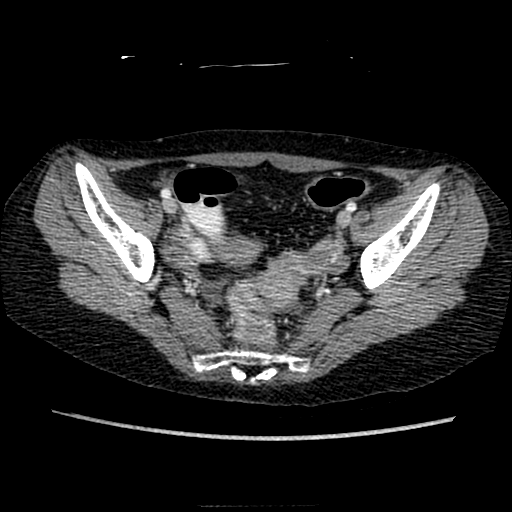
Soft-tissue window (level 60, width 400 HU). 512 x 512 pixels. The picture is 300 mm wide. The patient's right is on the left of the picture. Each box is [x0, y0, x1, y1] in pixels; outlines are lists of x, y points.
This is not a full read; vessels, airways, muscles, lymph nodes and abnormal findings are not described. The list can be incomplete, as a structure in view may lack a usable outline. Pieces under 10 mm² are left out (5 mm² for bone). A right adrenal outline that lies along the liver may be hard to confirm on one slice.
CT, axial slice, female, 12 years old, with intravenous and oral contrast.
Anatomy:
| Organ or tissue | Where |
|---|---|
| Small intestine | outline 190,164 224,168 235,173 240,180 236,190 219,198 225,227 223,234 213,245 213,260 209,263 199,261 186,243 176,203 162,179 166,169 |
| Large intestine | [214, 233, 263, 266]; outline 244,278 249,278 251,280 253,287 261,300 272,306 288,306 291,308 291,311 288,313 280,312 270,316 253,311 243,311 236,314 232,313 226,304 226,290 233,282; outline 337,233 341,233 343,236 346,244 343,253 350,258 348,267 341,273 329,275 324,278 308,277 298,273 273,269 267,265 269,258 282,252 290,250 307,251 319,240 326,237 332,238; [305, 176, 370, 210] |
| Rectum | [232, 313, 276, 349] |
| Uterus and cervix | [254, 269, 299, 305] |
| Bones | outline 78,163 91,174 114,212 135,232 140,232 151,243 154,262 150,276 146,281 135,279 130,273 127,273 129,270 87,214 76,175 76,164; [194, 356, 207, 359]; [194, 360, 228, 371]; outline 219,352 229,352 230,353 232,352 237,352 238,353 240,352 253,352 254,353 267,354 270,356 281,356 284,355 285,356 293,357 294,358 299,358 300,359 300,360 295,360 292,362 292,364 295,368 299,369 306,365 307,366 307,369 305,371 292,370 290,369 289,367 290,364 287,361 274,361 273,360 276,360 277,359 276,357 270,358 267,363 265,363 264,362 265,359 264,358 257,357 253,355 248,355 247,356 244,355 242,356 241,355 229,355 225,353 222,355 216,355 215,354 210,357 209,356 213,354 217,354; [231, 367, 245, 380]; [252, 368, 276, 381]; outline 432,184 436,184 439,190 430,221 421,239 388,280 374,288 369,288 363,281 360,267 363,251 402,219 418,199 417,196 421,195 |
| Skin surface | outline 218,128 341,134 442,152 466,162 510,213 510,299 493,346 450,375 411,391 388,392 316,407 272,407 202,399 133,383 61,351 12,319 1,300 1,211 18,183 51,148 78,138 147,141 |